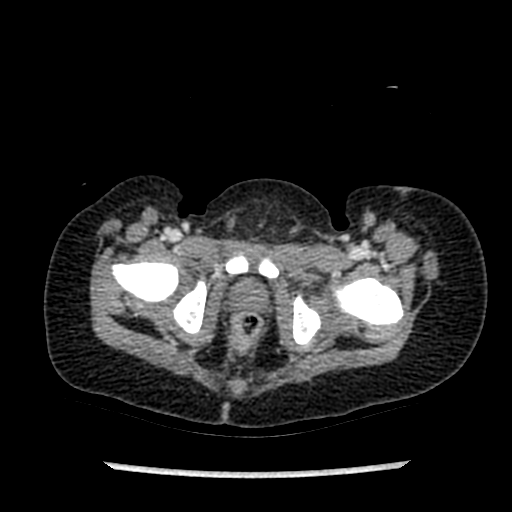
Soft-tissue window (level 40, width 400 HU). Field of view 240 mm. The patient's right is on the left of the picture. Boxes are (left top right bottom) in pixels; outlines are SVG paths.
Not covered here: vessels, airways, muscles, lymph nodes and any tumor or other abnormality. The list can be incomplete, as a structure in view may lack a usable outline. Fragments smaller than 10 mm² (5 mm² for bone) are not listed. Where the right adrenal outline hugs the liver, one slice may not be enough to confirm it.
Pediatric CT, axial slice, 2 y, boy, with intravenous contrast.
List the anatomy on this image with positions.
- Urinary bladder: (230 278 268 311)
- Rectum: (230 312 263 355)
- Right proximal femur: (113 261 178 302)
- Left proximal femur: (336 278 402 324)
- Other bones: (173 281 206 333); (226 256 247 273); (259 259 278 277); (293 297 320 344)
- Skin surface: outline M142 175L158 176L170 182L183 203L192 210L203 207L235 184L260 178L299 186L335 213L342 209L354 192L373 185L416 187L443 196L471 224L485 261L486 311L471 353L453 375L420 395L337 417L265 429L193 423L73 387L57 372L47 348L43 297L50 258L60 234L74 216L113 186Z